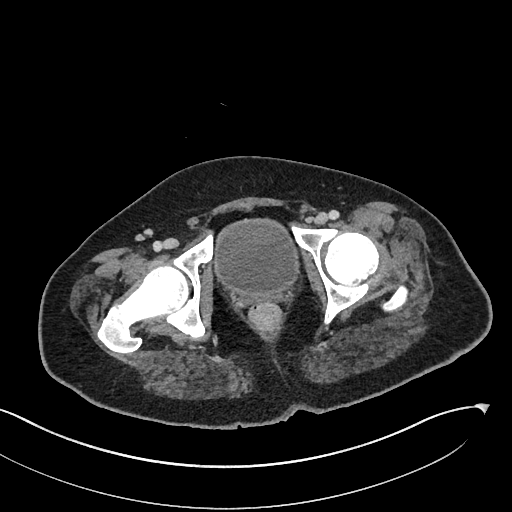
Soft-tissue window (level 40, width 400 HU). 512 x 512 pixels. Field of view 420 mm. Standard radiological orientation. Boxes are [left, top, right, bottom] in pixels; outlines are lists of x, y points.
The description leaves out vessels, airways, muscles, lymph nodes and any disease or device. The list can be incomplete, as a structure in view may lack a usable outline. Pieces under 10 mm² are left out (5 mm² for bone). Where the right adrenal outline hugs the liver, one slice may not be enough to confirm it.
CT, axial slice, 15 y, boy, with contrast.
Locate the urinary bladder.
Outline 250,218 266,218 279,223 296,247 298,276 289,287 278,293 251,295 236,291 224,285 214,271 215,244 219,232 232,222; about 37.2 cm² on this slice.
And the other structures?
- Rectum: outline 262,301 270,301 277,304 283,313 283,319 280,326 269,332 257,328 249,320 247,316 248,310 251,305 256,302; about 6.0 cm² on this slice
- Right femoral head: outline 159,266 174,268 185,278 188,293 184,303 171,313 151,315 130,324 129,335 132,338 141,338 141,343 135,350 129,352 112,350 97,335 105,317 111,307 122,303 138,289 145,276; about 25.0 cm² on this slice
- Left femoral head: outline 347,232 356,232 367,237 374,244 378,254 378,263 375,272 361,279 356,286 349,286 339,282 331,276 325,266 325,257 328,252 329,243 336,237; outline 401,284 405,286 407,289 407,297 405,301 398,307 389,311 385,311 382,307 383,304 392,297; about 17.6 cm² on this slice
- Other bones: outline 209,235 212,237 211,259 206,262 201,262 197,266 197,275 200,284 198,310 199,317 205,330 202,335 193,337 184,333 166,319 170,314 185,305 194,295 194,287 191,279 174,263 174,260; outline 293,226 306,229 337,230 334,238 325,241 321,245 319,260 322,271 326,277 336,285 340,283 349,287 356,287 363,284 367,284 368,286 367,291 358,300 340,310 328,322 325,321 325,312 328,301 326,287 314,257 296,241 292,231
- Outer skin contour: outline 234,156 280,158 339,170 388,186 422,206 449,232 487,293 491,304 491,324 485,336 450,363 385,393 322,413 298,411 283,421 260,427 204,429 130,417 95,405 54,379 40,355 38,317 42,295 56,269 95,230 169,176 195,164